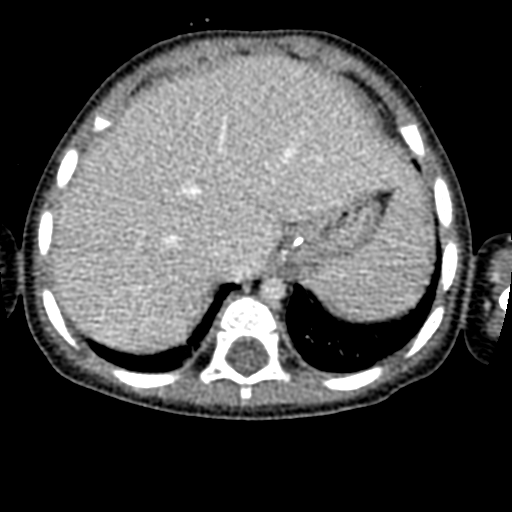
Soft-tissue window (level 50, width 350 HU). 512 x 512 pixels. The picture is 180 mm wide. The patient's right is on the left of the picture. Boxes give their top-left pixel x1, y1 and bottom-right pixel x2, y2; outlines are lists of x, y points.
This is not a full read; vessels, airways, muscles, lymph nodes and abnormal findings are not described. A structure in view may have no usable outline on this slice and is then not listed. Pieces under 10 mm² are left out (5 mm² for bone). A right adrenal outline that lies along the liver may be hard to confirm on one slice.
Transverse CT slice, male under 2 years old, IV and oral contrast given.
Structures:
Liver: outline [260, 55, 296, 58, 350, 83, 366, 99, 411, 162, 412, 171, 393, 187, 375, 195, 350, 201, 310, 219, 288, 222, 264, 271, 246, 281, 218, 280, 211, 287, 193, 327, 179, 342, 152, 351, 126, 351, 90, 339, 72, 324, 60, 307, 49, 277, 54, 214, 84, 152, 114, 122, 128, 99, 148, 84, 204, 62]
Right lung: outline [96, 346, 99, 346, 119, 355, 132, 357, 153, 357, 171, 351, 176, 351, 177, 364, 167, 369, 131, 368, 116, 363, 100, 354, 95, 348]; x1=203 y1=302 x2=218 y2=328
Spinal canal: x1=226 y1=336 x2=266 y2=377
Esophagus: x1=284 y1=226 x2=311 y2=259
Left lung: outline [435, 274, 431, 305, 418, 330, 402, 347, 369, 367, 352, 372, 321, 370, 309, 364, 294, 347, 287, 330, 285, 311, 296, 286, 309, 291, 333, 316, 351, 323, 369, 324, 397, 319, 414, 308]
Stomach: outline [367, 198, 377, 199, 381, 203, 381, 212, 375, 230, 362, 245, 340, 257, 308, 259, 299, 262, 313, 241, 312, 222, 314, 220, 342, 206]
Spleen: outline [414, 170, 422, 180, 430, 215, 431, 259, 427, 281, 416, 300, 396, 316, 382, 321, 358, 322, 327, 297, 315, 279, 312, 266, 316, 262, 338, 260, 360, 250, 378, 230, 390, 196]
Bones: x1=38 y1=212 x2=52 y2=254; outline [46, 290, 50, 292, 53, 296, 66, 331, 73, 340, 74, 344, 70, 343, 58, 331, 50, 320, 44, 305, 43, 293]; x1=57 y1=150 x2=77 y2=186; x1=114 y1=370 x2=174 y2=387; outline [242, 298, 251, 298, 264, 305, 271, 314, 275, 327, 270, 333, 277, 335, 276, 359, 280, 369, 288, 377, 286, 380, 283, 378, 261, 379, 249, 384, 239, 383, 228, 377, 219, 377, 208, 382, 201, 378, 202, 373, 212, 362, 218, 344, 218, 333, 226, 330, 222, 327, 221, 322, 227, 308] with a hole [241, 335, 258, 338, 270, 355, 269, 363, 247, 378, 232, 369, 223, 358, 230, 344]; x1=325 y1=368 x2=380 y2=390; x1=401 y1=125 x2=423 y2=155; outline [440, 307, 442, 309, 442, 313, 441, 319, 437, 327, 416, 351, 408, 355, 425, 323, 432, 313, 437, 308]; x1=434 y1=179 x2=451 y2=226; x1=442 y1=243 x2=457 y2=289
Skin surface: outline [278, 28, 317, 30, 340, 36, 366, 49, 390, 67, 419, 103, 449, 158, 469, 214, 473, 247, 479, 248, 486, 239, 495, 235, 510, 235, 511, 272, 507, 305, 510, 312, 493, 342, 487, 363, 477, 360, 467, 349, 460, 332, 444, 362, 425, 377, 385, 399, 338, 413, 294, 419, 234, 420, 168, 413, 129, 403, 71, 381, 53, 367, 37, 345, 26, 325, 23, 299, 20, 297, 13, 309, 1, 301, 1, 231, 10, 230, 15, 241, 19, 245, 22, 243, 25, 213, 52, 152, 93, 92, 127, 59, 152, 44, 184, 33, 204, 29]